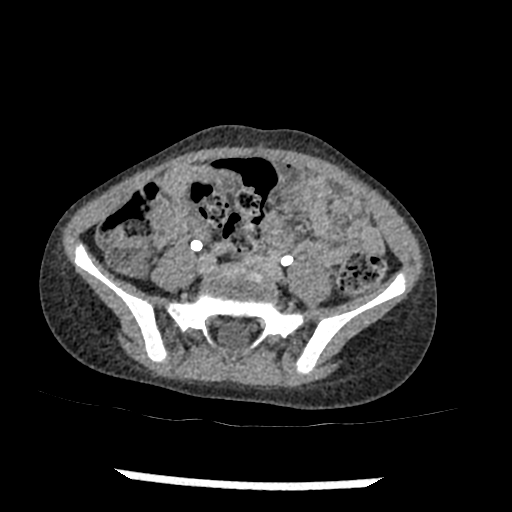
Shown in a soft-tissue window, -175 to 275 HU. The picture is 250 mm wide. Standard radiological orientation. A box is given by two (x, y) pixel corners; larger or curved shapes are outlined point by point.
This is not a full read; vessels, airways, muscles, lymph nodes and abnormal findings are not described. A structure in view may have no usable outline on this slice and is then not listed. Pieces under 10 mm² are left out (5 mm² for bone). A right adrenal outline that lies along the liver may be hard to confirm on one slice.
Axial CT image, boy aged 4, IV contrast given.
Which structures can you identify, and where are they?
- Small intestine: outline (203, 160) (207, 161) (207, 171) (194, 176) (184, 185) (189, 200) (186, 226) (191, 238) (185, 242) (175, 243) (160, 253) (160, 228) (152, 206) (141, 187) (150, 178) (172, 166); outline (305, 167) (345, 185) (360, 196) (383, 239) (383, 255) (376, 255) (355, 244) (340, 264) (323, 266) (298, 261) (286, 251) (266, 242) (265, 226) (270, 212) (291, 222) (300, 222) (310, 215)
- Large intestine: outline (137, 188) (149, 204) (159, 231) (157, 261) (143, 277) (132, 277) (114, 271) (95, 242) (98, 225); outline (234, 156) (270, 158) (301, 170) (305, 176) (305, 198) (309, 210) (303, 219) (290, 220) (271, 209) (264, 222) (263, 247) (242, 255) (231, 242) (200, 239) (188, 226) (192, 202) (187, 185) (206, 175) (211, 161); outline (357, 246) (361, 247) (371, 255) (382, 259) (386, 264) (386, 268) (381, 282) (377, 287) (363, 293) (349, 295) (342, 293) (337, 288) (336, 275) (338, 269) (345, 262) (350, 251)
- Bones: outline (79, 245) (83, 247) (91, 262) (102, 275) (118, 288) (147, 302) (152, 307) (156, 329) (166, 353) (162, 360) (155, 361) (148, 355) (141, 328) (122, 298) (101, 280) (76, 264) (75, 250); outline (203, 295) (235, 302) (270, 303) (280, 314) (298, 314) (302, 317) (302, 321) (285, 337) (279, 333) (268, 334) (253, 346) (264, 331) (265, 323) (261, 317) (247, 314) (218, 313) (208, 316) (204, 321) (206, 332) (211, 338) (212, 343) (210, 343) (200, 328) (188, 327) (182, 330) (168, 311) (170, 304) (192, 304); outline (399, 274) (402, 274) (405, 280) (405, 288) (399, 295) (368, 308) (352, 317) (332, 336) (319, 354) (313, 367) (306, 373) (298, 371) (296, 364) (314, 334) (318, 324) (324, 318) (349, 312) (371, 301) (386, 289)
- Skin surface: outline (221, 125) (295, 130) (324, 141) (383, 185) (419, 227) (433, 265) (435, 324) (421, 361) (409, 377) (391, 392) (352, 407) (312, 410) (198, 397) (96, 371) (74, 358) (54, 336) (42, 308) (39, 279) (46, 245) (61, 217) (79, 199) (119, 173) (196, 132)